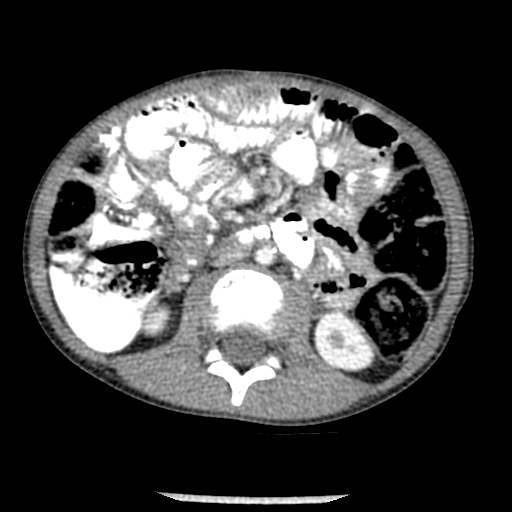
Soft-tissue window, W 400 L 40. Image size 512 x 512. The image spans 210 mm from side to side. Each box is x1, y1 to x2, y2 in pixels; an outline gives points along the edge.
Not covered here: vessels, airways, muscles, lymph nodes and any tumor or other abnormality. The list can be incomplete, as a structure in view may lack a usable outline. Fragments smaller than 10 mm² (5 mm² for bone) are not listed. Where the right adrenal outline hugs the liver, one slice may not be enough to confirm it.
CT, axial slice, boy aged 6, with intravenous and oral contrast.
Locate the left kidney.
Outline [330, 311, 341, 312, 348, 316, 368, 340, 374, 352, 374, 359, 368, 367, 355, 371, 345, 370, 330, 365, 320, 356, 314, 342, 315, 328, 322, 315]; area 4.5 cm².
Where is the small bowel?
Outline [238, 80, 280, 82, 336, 96, 377, 114, 401, 133, 389, 154, 387, 182, 368, 199, 354, 222, 355, 234, 369, 255, 374, 279, 346, 310, 323, 304, 303, 274, 273, 242, 245, 242, 232, 222, 220, 229, 203, 260, 189, 273, 187, 285, 175, 294, 168, 294, 170, 263, 163, 241, 147, 229, 113, 219, 103, 207, 102, 186, 109, 163, 99, 140, 110, 128, 131, 112, 153, 102]; area 75.8 cm².
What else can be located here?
- Duodenum: x1=210 y1=235 x2=238 y2=254
- Large bowel: outline [90, 148, 101, 150, 106, 158, 100, 187, 99, 206, 103, 213, 120, 224, 140, 229, 155, 238, 168, 261, 165, 287, 148, 307, 132, 340, 115, 353, 96, 351, 72, 333, 58, 311, 48, 273, 47, 230, 54, 196, 71, 166]; outline [401, 140, 408, 140, 415, 146, 437, 187, 449, 227, 451, 249, 447, 275, 435, 298, 425, 335, 411, 358, 402, 366, 395, 367, 380, 358, 370, 337, 354, 319, 351, 308, 377, 279, 371, 254, 356, 235, 355, 223, 392, 179, 392, 152]; area 50.1 cm²
- Right kidney: x1=143 y1=303 x2=170 y2=337; area 1.2 cm²
- Bone: outline [214, 349, 218, 351, 221, 359, 231, 366, 241, 376, 257, 366, 268, 365, 269, 364, 267, 360, 271, 357, 277, 360, 278, 367, 270, 367, 275, 374, 273, 377, 252, 382, 245, 391, 241, 403, 239, 405, 234, 405, 231, 401, 232, 388, 229, 382, 222, 376, 208, 371, 208, 368, 213, 362, 208, 361, 206, 358, 210, 351]; outline [240, 269, 253, 270, 266, 275, 276, 282, 281, 290, 281, 306, 271, 315, 270, 321, 273, 324, 268, 330, 250, 322, 232, 324, 224, 329, 218, 329, 213, 321, 217, 318, 213, 315, 218, 312, 218, 307, 212, 304, 210, 297, 214, 286, 230, 271]
- Body surface (skin): outline [220, 68, 283, 72, 320, 78, 345, 87, 426, 134, 445, 154, 459, 179, 473, 231, 473, 272, 465, 302, 447, 343, 433, 364, 408, 387, 361, 413, 321, 425, 275, 427, 193, 416, 156, 407, 107, 385, 74, 364, 52, 343, 34, 314, 23, 276, 23, 233, 34, 192, 56, 154, 84, 125, 114, 104, 164, 81]